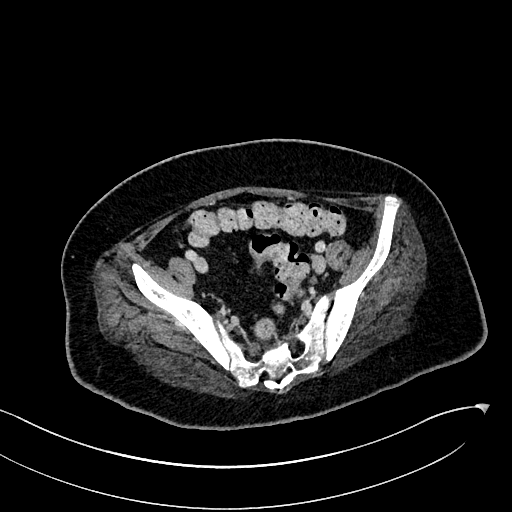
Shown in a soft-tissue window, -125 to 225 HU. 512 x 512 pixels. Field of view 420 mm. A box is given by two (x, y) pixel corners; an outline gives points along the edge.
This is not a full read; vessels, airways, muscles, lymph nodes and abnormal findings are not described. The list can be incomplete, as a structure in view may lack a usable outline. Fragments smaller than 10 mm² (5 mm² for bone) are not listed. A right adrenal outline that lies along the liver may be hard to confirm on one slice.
Transverse CT slice, male, 15 years old, with contrast.
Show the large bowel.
Outline (258, 200) (273, 202) (279, 206) (285, 202) (318, 202) (324, 206) (334, 204) (345, 214) (347, 224) (339, 236) (333, 236) (326, 231) (314, 236) (298, 236) (276, 227) (260, 229) (254, 226) (239, 232) (219, 231) (202, 248) (190, 243) (190, 230) (184, 226) (184, 220) (190, 212) (200, 208) (211, 211) (220, 207) (238, 209); outline (260, 232) (279, 234) (283, 242) (295, 241) (310, 260) (309, 274) (302, 282) (305, 289) (304, 295) (288, 304) (280, 316) (270, 310) (274, 299) (272, 292) (275, 281) (272, 272) (273, 264) (269, 261) (264, 262) (260, 276) (250, 272) (248, 268) (251, 260) (249, 242) (255, 234); (253, 316)-(275, 340).
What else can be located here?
Bone: outline (135, 264) (165, 290) (198, 304) (211, 318) (219, 339) (224, 337) (221, 327) (244, 359) (253, 364) (259, 364) (267, 352) (283, 344) (287, 346) (292, 358) (299, 359) (306, 348) (299, 334) (310, 322) (318, 301) (325, 297) (327, 307) (323, 313) (323, 347) (318, 352) (317, 368) (296, 374) (283, 387) (269, 388) (264, 383) (267, 380) (278, 384) (293, 369) (288, 366) (280, 377) (273, 378) (262, 367) (257, 373) (256, 383) (241, 384) (183, 324) (141, 292) (132, 270); outline (388, 197) (395, 199) (397, 207) (387, 256) (363, 287) (357, 298) (353, 316) (345, 336) (333, 356) (327, 359) (326, 324) (334, 306) (336, 292) (353, 283) (370, 263) (376, 250)
Body surface (skin): outline (269, 138) (311, 140) (342, 146) (393, 162) (420, 178) (442, 204) (467, 260) (487, 327) (482, 345) (461, 361) (429, 371) (340, 409) (309, 419) (249, 429) (221, 431) (178, 427) (124, 407) (81, 385) (73, 376) (66, 356) (66, 302) (61, 278) (64, 248) (80, 219) (120, 182) (157, 162) (201, 148)